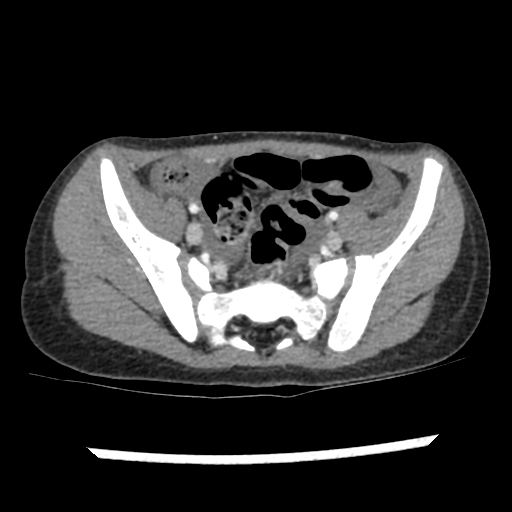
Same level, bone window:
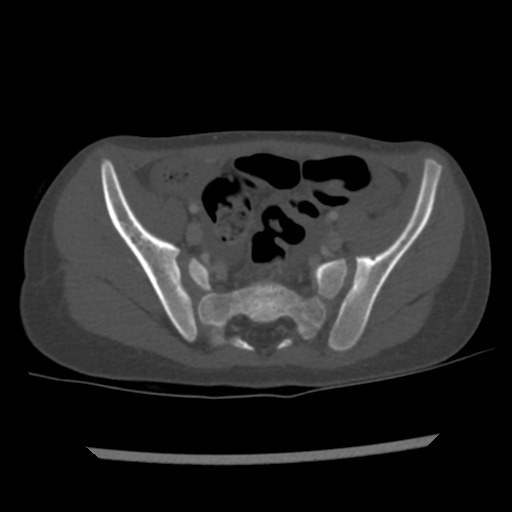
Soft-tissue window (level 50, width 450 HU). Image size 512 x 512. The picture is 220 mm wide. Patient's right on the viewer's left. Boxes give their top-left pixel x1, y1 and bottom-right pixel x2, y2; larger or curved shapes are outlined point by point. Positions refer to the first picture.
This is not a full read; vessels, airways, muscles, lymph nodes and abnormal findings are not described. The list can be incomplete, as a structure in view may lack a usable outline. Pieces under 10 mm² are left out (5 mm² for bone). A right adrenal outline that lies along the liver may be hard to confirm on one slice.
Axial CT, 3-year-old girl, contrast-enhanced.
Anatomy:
Large intestine: x1=159 y1=162 x2=190 y2=188; outline [260, 150, 297, 159, 357, 154, 368, 161, 373, 177, 370, 186, 346, 204, 323, 211, 307, 227, 304, 241, 288, 249, 284, 264, 259, 271, 250, 262, 245, 240, 226, 244, 215, 235, 202, 207, 200, 194, 204, 185, 233, 158]
Bones: outline [104, 158, 113, 164, 124, 195, 142, 225, 179, 252, 176, 260, 181, 272, 181, 283, 191, 298, 197, 327, 197, 334, 192, 341, 184, 338, 176, 329, 140, 264, 110, 221, 100, 177, 100, 165]; outline [193, 257, 208, 269, 212, 292, 226, 294, 258, 282, 273, 282, 292, 290, 304, 300, 317, 296, 325, 305, 325, 318, 315, 334, 305, 339, 297, 330, 297, 323, 288, 315, 271, 321, 254, 321, 247, 315, 238, 313, 226, 321, 220, 332, 226, 342, 216, 344, 212, 341, 213, 327, 203, 324, 197, 313, 198, 303, 207, 292, 198, 286, 188, 273, 187, 265]; x1=229 y1=337 x2=253 y2=350; x1=277 y1=338 x2=292 y2=349; x1=313 y1=258 x2=348 y2=299; outline [426, 158, 431, 158, 442, 166, 430, 218, 381, 287, 357, 341, 343, 351, 334, 350, 328, 345, 328, 339, 340, 305, 352, 284, 355, 257, 373, 257, 387, 248, 400, 234, 414, 208]
Skin surface: outline [238, 131, 322, 131, 388, 142, 421, 142, 449, 155, 473, 192, 489, 245, 487, 298, 481, 317, 467, 341, 450, 357, 428, 369, 328, 388, 252, 389, 121, 381, 74, 371, 44, 354, 30, 339, 22, 320, 24, 258, 35, 212, 62, 169, 82, 150, 107, 138]